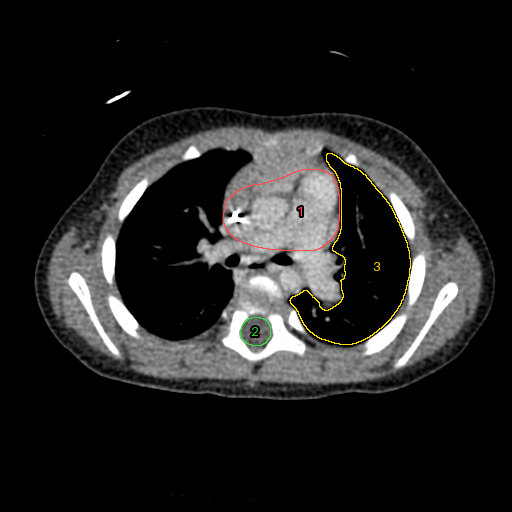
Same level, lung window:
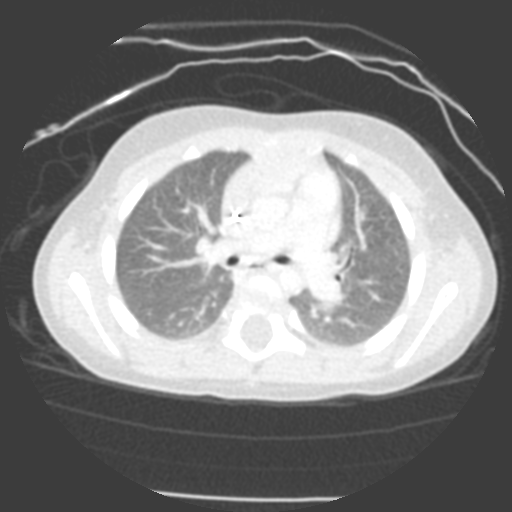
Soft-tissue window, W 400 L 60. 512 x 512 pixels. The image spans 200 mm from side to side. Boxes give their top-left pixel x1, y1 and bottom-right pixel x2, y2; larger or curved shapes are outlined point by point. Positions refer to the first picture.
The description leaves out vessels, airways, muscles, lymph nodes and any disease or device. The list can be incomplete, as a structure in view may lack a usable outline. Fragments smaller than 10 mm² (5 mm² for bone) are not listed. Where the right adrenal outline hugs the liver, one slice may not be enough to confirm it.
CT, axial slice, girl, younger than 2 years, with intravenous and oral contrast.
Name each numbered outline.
1: heart
2: spinal canal
3: left lung
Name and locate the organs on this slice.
Spinal canal: x1=240 y1=317 x2=270 y2=345
Right lung: outline [215, 150, 243, 152, 246, 159, 224, 186, 219, 220, 212, 223, 204, 210, 198, 209, 198, 217, 205, 230, 194, 246, 194, 256, 180, 264, 197, 264, 206, 275, 215, 266, 221, 267, 232, 282, 231, 292, 217, 317, 206, 327, 176, 337, 161, 335, 137, 319, 122, 295, 116, 276, 120, 233, 148, 189, 174, 168]; 22.8 cm²
Left lung: outline [327, 153, 336, 155, 366, 175, 391, 206, 409, 250, 409, 277, 397, 310, 376, 332, 352, 344, 334, 343, 314, 335, 303, 324, 289, 300, 307, 290, 327, 310, 343, 296, 340, 280, 345, 274, 345, 260, 332, 250, 341, 228, 341, 189, 335, 172, 326, 161]; 17.3 cm²
Heart: outline [302, 169, 324, 170, 332, 175, 337, 185, 338, 226, 326, 244, 315, 250, 268, 249, 239, 241, 226, 230, 223, 211, 232, 194, 245, 186, 274, 180]; 11.7 cm²
Thymus: outline [268, 159, 309, 159, 318, 162, 319, 166, 299, 167, 292, 169, 276, 177, 257, 182, 245, 183, 231, 192, 227, 194, 226, 193, 230, 183, 242, 169, 253, 162]; 2.1 cm²
Esophagus: x1=246 y1=259 x2=271 y2=270
Bones: outline [74, 272, 79, 274, 83, 278, 89, 291, 91, 305, 97, 320, 109, 340, 116, 348, 118, 352, 116, 354, 112, 352, 104, 342, 81, 300, 70, 286, 68, 280]; x1=101 y1=237 x2=114 y2=282; x1=109 y1=296 x2=137 y2=336; x1=119 y1=180 x2=147 y2=219; x1=187 y1=148 x2=198 y2=157; outline [238, 310, 247, 312, 247, 317, 239, 329, 239, 337, 252, 353, 258, 354, 261, 352, 271, 340, 273, 331, 269, 317, 270, 315, 276, 314, 281, 317, 286, 330, 304, 345, 303, 352, 300, 354, 289, 350, 277, 350, 265, 357, 252, 360, 226, 346, 223, 340, 229, 334, 232, 317]; x1=250 y1=276 x2=279 y2=295; x1=288 y1=311 x2=302 y2=330; x1=348 y1=156 x2=354 y2=161; outline [402, 315, 405, 316, 405, 320, 395, 337, 379, 351, 367, 354, 366, 344, 368, 341, 393, 320]; x1=390 y1=193 x2=414 y2=238; outline [451, 282, 457, 286, 457, 293, 438, 314, 408, 359, 402, 365, 397, 365, 398, 361, 412, 345, 428, 320, 436, 298, 441, 289]; x1=409 y1=255 x2=425 y2=304
Skin surface: outline [194, 107, 224, 107, 268, 114, 351, 113, 389, 124, 412, 139, 472, 216, 493, 264, 491, 306, 466, 347, 439, 370, 404, 387, 307, 400, 231, 398, 141, 387, 100, 375, 74, 357, 51, 332, 36, 297, 35, 270, 44, 242, 58, 219, 125, 134, 160, 114]